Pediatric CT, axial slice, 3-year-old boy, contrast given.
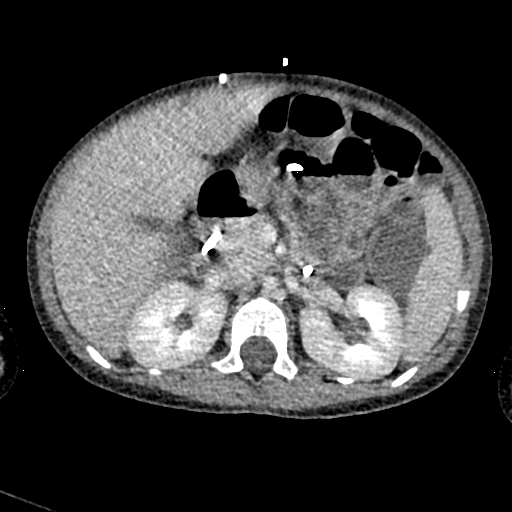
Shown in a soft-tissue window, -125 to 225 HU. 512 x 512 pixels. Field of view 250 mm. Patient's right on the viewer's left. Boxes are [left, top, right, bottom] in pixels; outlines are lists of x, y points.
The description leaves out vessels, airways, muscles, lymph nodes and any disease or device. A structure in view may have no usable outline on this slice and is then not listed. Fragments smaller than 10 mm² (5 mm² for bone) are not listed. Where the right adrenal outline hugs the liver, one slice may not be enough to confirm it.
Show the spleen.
Outline 433,187 444,193 453,214 462,252 461,272 455,304 442,332 421,357 407,361 404,355 405,311 414,277 430,253 424,194.
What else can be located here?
Spinal canal: [242, 339, 273, 370]
Liver: outline 268,86 283,88 261,103 243,131 230,144 202,155 210,166 199,180 189,207 177,220 171,223 147,210 135,216 137,228 151,236 163,237 166,248 157,271 129,313 121,353 115,357 102,351 84,338 69,320 58,295 52,268 52,222 70,176 106,135 148,112 197,96
Gallbladder: [136, 212, 163, 233]
Stomach: [241, 161, 272, 196]
Pancreas: [226, 216, 272, 266]
Duodenum: outline 224,167 232,167 238,171 243,187 261,203 262,210 259,215 234,219 226,224 225,259 215,271 202,277 196,275 191,266 193,250 202,234 196,216 196,194 206,175
Small intestine: outline 388,124 404,126 423,141 441,161 445,171 444,183 441,186 431,185 423,191 418,220 387,212 377,212 372,216 365,233 362,255 364,277 358,284 340,291 298,276 288,263 292,240 275,206 277,176 272,159 274,151 282,146 317,148 345,135 366,142
Large intestine: [158, 216, 197, 279]; outline 289,92 309,92 327,96 340,101 348,108 369,111 385,123 367,140 350,133 341,133 318,144 303,143 290,134 271,135 260,131 256,127 256,118 261,108 275,96; outline 378,214 388,214 416,222 425,231 427,250 407,290 401,297 378,285 366,267 368,230
Right kidney: outline 171,281 183,282 193,290 219,292 226,302 223,321 213,344 195,360 173,367 146,365 138,361 128,348 128,324 144,298 158,286
Left kidney: outline 361,286 374,287 389,295 397,305 402,321 401,346 394,366 384,375 371,379 349,377 321,364 306,351 301,335 302,311 317,307 329,315 333,329 347,345 363,342 369,331 368,321 347,303 349,292
Bones: [89, 348, 107, 366]; [150, 368, 159, 374]; outline 258,298 263,298 274,304 283,315 287,336 287,355 296,370 290,378 275,371 274,364 277,351 273,342 263,333 250,335 242,342 239,348 242,366 239,370 221,371 214,365 230,351 234,317 244,305; [339, 378, 350, 383]; [394, 369, 414, 385]; [458, 291, 468, 309]
Skin surface: [1, 318, 17, 394]; outline 232,70 264,70 289,75 310,72 374,90 404,106 426,124 455,153 471,175 489,224 491,282 483,318 467,356 437,388 402,405 330,419 186,411 123,397 87,381 58,354 44,334 28,286 26,242 34,206 56,163 83,134 127,102 174,82; outline 509,354 510,358 504,367 503,374 501,377 501,395 505,406 510,411 510,415 502,408 498,396 498,376 500,368 504,359